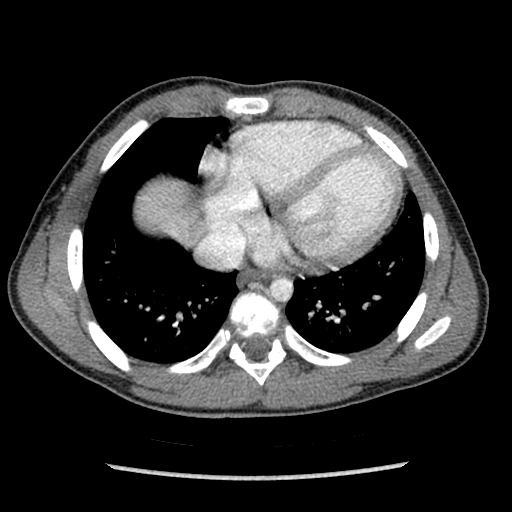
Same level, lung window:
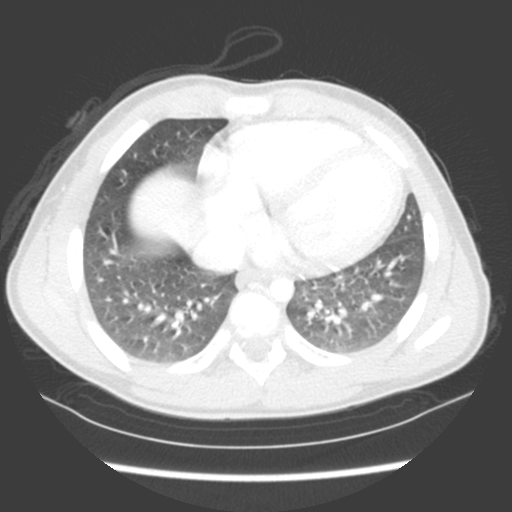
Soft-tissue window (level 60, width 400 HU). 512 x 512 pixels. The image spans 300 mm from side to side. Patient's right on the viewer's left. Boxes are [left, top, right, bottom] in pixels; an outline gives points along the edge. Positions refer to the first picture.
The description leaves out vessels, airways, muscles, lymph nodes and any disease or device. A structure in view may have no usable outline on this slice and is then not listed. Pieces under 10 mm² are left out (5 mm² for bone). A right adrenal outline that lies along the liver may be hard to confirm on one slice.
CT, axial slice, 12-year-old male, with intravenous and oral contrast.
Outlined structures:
| Organ or tissue | Where |
|---|---|
| Right lung | outline 166,118 224,118 227,121 203,146 193,176 176,167 159,169 137,186 129,202 129,223 147,252 159,254 174,244 209,274 232,273 235,276 233,282 237,290 224,319 204,347 183,359 176,359 171,354 159,359 134,355 118,344 98,320 84,277 84,232 102,181 147,130 with a hole 114,238 118,249 116,255 109,252 with a hole 214,295 218,298 211,306 203,301 205,297 with a hole 188,299 193,301 191,308 198,317 193,320 186,314 182,332 173,339 175,332 169,326 169,320 with a hole 141,301 152,306 148,314 137,308 with a hole 161,311 166,314 166,319 153,325; 66.5 cm² |
| Liver | outline 158,176 166,176 191,184 197,190 205,231 200,239 189,248 183,247 166,232 141,229 134,221 133,204 136,194 147,181; 12.9 cm² |
| Heart | outline 259,118 334,120 364,137 395,165 403,188 399,208 385,234 360,258 321,275 293,275 243,259 213,234 200,195 200,159 217,134 233,125; 88.2 cm² |
| Spinal canal | [245, 335, 270, 359] |
| Esophagus | [245, 268, 269, 279] |
| Left lung | outline 409,194 414,196 419,208 423,232 423,272 410,305 393,328 371,345 353,348 337,343 329,346 312,343 294,327 286,314 286,307 294,295 295,282 339,272 375,250 398,223 with a hole 394,259 396,262 391,274 386,276 387,266 with a hole 373,293 383,297 362,311 361,304 with a hole 317,299 335,312 340,301 348,312 344,321 351,330 349,332 342,324 340,335 335,326 327,325 319,317 314,317 309,323 306,314; 34.0 cm² |
| Bones | [67, 229, 82, 290]; outline 89,322 93,322 96,324 121,350 127,359 127,365 129,368 127,370 122,369 113,363 96,345 92,339 88,328; outline 141,120 143,120 147,124 146,127 119,157 111,165 103,170 102,165 108,152 113,145 125,132; outline 221,330 227,330 229,332 229,339 217,351 212,360 205,367 187,373 178,373 170,370 174,365 192,358 202,352 212,342; [226, 98, 268, 113]; outline 276,339 279,340 282,349 285,352 285,355 281,361 270,371 262,384 260,384 253,376 249,374 229,355 231,348 235,343 244,354 245,359 248,363 266,363 269,361 268,354 272,349 274,340; [231, 293, 278, 337]; outline 287,326 289,326 306,342 317,348 322,353 335,355 348,361 339,365 320,365 307,360 289,345 286,339 285,329; outline 366,127 371,127 390,139 403,154 407,165 405,167 393,160 375,142 368,133; outline 422,293 426,295 426,299 424,309 420,318 413,329 403,339 398,341 398,326 417,297; outline 447,316 450,319 446,329 432,342 420,348 416,347 416,340 437,321; [424, 214, 438, 259] |
| Skin surface | outline 182,76 209,76 245,84 281,80 324,82 358,92 400,118 420,141 455,200 487,283 487,322 474,353 462,365 441,377 354,405 303,415 210,419 174,415 132,403 74,372 39,345 16,318 7,293 10,267 38,204 65,162 111,110 143,88 |